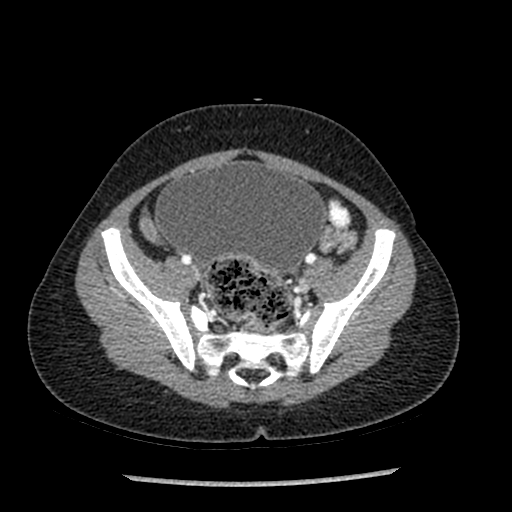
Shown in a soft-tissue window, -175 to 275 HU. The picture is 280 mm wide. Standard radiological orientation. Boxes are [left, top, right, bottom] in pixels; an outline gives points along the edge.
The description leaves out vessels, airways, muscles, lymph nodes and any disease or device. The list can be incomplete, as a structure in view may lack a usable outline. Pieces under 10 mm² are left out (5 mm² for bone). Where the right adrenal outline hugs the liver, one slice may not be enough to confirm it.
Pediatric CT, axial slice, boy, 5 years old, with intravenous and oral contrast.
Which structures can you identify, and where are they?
Small bowel: outline 144,210 147,211 151,219 157,234 157,242 152,242 148,240 140,229 140,218; outline 334,198 338,200 349,214 349,224 346,227 340,227 336,225 329,218 329,205
Large bowel: outline 229,257 245,257 268,273 268,282 263,295 255,307 239,321 227,317 212,303 205,285 205,275 209,267 217,261; outline 328,225 344,231 354,231 357,235 355,246 352,249 341,254 337,254 334,250 327,253 323,253 319,248 319,245 322,234
Bladder: outline 231,162 256,162 278,168 309,184 321,197 325,207 323,227 315,243 292,270 272,271 245,254 225,255 202,266 160,233 155,208 167,184 182,176
Rectum: outline 273,275 278,276 288,286 293,299 293,307 291,313 283,323 269,331 260,331 252,327 248,323 247,319 255,311 264,298 270,286
Bone: outline 111,227 119,230 126,258 140,281 156,297 164,301 179,302 179,310 183,315 193,344 195,358 191,369 183,364 165,332 156,321 151,320 153,316 145,306 116,279 101,234; [191, 306, 207, 331]; outline 379,229 395,234 386,270 355,308 358,313 351,314 317,371 310,371 308,354 297,374 289,376 286,374 289,366 285,357 276,351 260,360 280,374 272,383 260,384 271,374 268,368 245,366 235,374 246,385 237,384 229,376 229,369 242,358 236,351 229,351 221,357 219,373 215,377 206,373 204,359 198,352 198,344 204,334 303,334 305,343 302,345 309,347 309,353 314,325 324,310 324,304 343,299 358,284 371,259 375,232; [299, 311, 309, 325]
Body surface (skin): outline 245,102 284,104 321,114 353,133 380,162 409,206 420,234 445,272 455,297 460,335 449,375 431,397 401,415 368,427 307,439 220,444 172,441 117,429 72,411 46,388 36,372 28,346 30,303 52,257 109,169 138,137 161,121 186,110